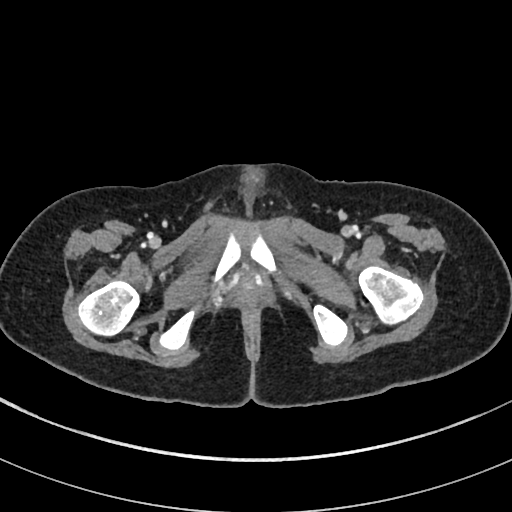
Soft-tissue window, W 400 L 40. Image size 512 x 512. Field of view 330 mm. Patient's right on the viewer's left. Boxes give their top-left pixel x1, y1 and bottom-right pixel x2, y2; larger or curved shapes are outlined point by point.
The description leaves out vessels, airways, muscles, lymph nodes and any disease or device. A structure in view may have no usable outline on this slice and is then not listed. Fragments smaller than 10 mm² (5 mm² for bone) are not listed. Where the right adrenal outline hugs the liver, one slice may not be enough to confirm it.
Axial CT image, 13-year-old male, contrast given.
On this slice:
- Right proximal femur: x1=79 y1=281 x2=138 y2=335; 9.6 cm²
- Left proximal femur: x1=359 y1=267 x2=422 y2=323; 10.0 cm²
- Other bones: outline [190, 311, 193, 312, 193, 317, 189, 325, 184, 342, 176, 349, 170, 349, 163, 346, 160, 343, 160, 338, 162, 335]; outline [231, 236, 233, 236, 234, 240, 239, 246, 239, 257, 217, 280, 215, 278, 216, 270]; outline [259, 237, 262, 239, 272, 255, 275, 265, 275, 268, 272, 270, 262, 265, 251, 255, 252, 247]; x1=313 y1=305 x2=347 y2=345
- Skin surface: outline [264, 163, 286, 164, 326, 180, 403, 184, 455, 203, 483, 228, 510, 266, 510, 326, 484, 355, 444, 377, 362, 399, 289, 409, 257, 403, 197, 407, 119, 395, 59, 371, 1, 333, 1, 259, 25, 228, 55, 201, 87, 188, 152, 186, 214, 166]